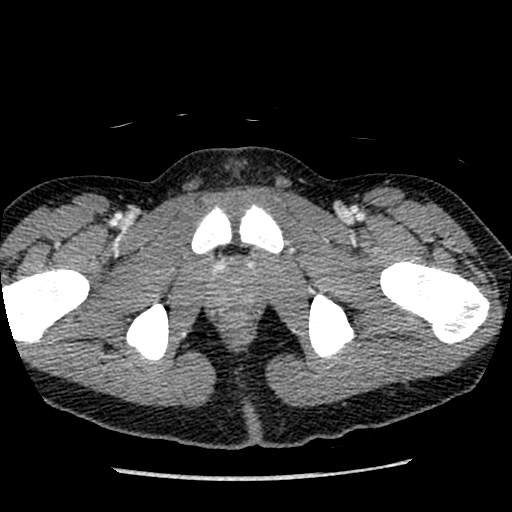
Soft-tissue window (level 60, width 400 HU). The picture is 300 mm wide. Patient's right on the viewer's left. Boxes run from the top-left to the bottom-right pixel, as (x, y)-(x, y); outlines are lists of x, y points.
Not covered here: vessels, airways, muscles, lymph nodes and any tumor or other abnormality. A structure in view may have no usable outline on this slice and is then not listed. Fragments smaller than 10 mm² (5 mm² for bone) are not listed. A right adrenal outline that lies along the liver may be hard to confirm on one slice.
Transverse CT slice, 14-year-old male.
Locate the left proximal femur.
Outline (403, 262) (454, 274) (471, 282) (487, 301) (487, 311) (482, 322) (471, 334) (459, 341) (441, 341) (430, 321) (389, 297) (382, 288) (382, 272).
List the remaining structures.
Rectum: (222, 308)-(253, 337)
Prostate: outline (229, 254) (238, 254) (245, 257) (257, 275) (264, 293) (264, 306) (261, 312) (245, 305) (212, 307) (206, 301) (207, 283) (212, 267) (216, 261)
Right proximal femur: outline (53, 271) (73, 271) (81, 275) (88, 284) (87, 295) (79, 304) (56, 319) (38, 339) (19, 342) (10, 327) (2, 291) (6, 286) (20, 280)
Other bones: (126, 303)-(168, 360); (191, 207)-(231, 253); (239, 205)-(284, 253); (308, 294)-(353, 357)
Skin surface: outline (244, 146) (280, 150) (331, 178) (383, 172) (428, 178) (459, 196) (510, 249) (510, 298) (491, 355) (470, 390) (434, 409) (384, 427) (355, 431) (298, 447) (231, 450) (202, 449) (124, 435) (62, 411) (42, 396) (23, 362) (1, 303) (1, 215) (6, 208) (19, 195) (48, 180) (80, 175) (146, 180) (197, 150)